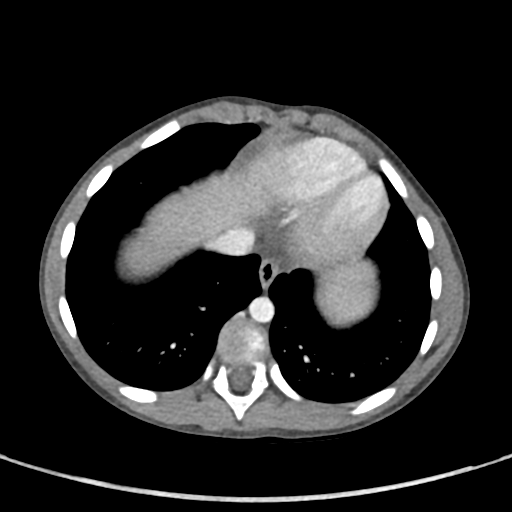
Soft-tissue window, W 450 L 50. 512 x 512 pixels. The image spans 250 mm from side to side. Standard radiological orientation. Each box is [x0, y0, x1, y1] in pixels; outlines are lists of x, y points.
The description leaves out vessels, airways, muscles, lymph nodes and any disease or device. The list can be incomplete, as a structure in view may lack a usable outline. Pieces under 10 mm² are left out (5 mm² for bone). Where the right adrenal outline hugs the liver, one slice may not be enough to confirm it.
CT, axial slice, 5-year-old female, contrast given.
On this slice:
Spinal canal: [229, 364, 253, 389]. Right lung at outline 195,124 252,124 258,128 258,133 225,164 210,167 192,179 178,183 152,201 133,224 120,228 107,260 109,280 123,291 143,290 199,252 234,258 255,255 259,259 257,279 261,290 222,323 213,352 196,379 174,389 139,387 115,377 86,350 66,296 68,257 82,215 92,197 110,177 143,150. The left lung is at outline 389,185 415,221 427,253 429,315 419,348 407,366 376,391 348,401 311,399 286,380 272,352 270,327 276,315 276,304 270,296 270,287 281,274 289,276 301,272 309,280 309,299 313,310 326,328 342,334 366,323 380,307 384,293 384,270 372,250 392,207. Heart at outline 314,136 342,142 363,157 381,180 386,209 378,230 365,245 333,263 312,266 287,261 269,247 246,196 244,179 250,165 268,150 290,140. Esophagus at [260, 260, 277, 288]. Liver at outline 245,164 242,187 254,216 252,226 237,226 218,233 145,277 129,278 122,274 119,260 126,242 164,199 214,176 231,173; [260, 132, 285, 152]; outline 353,256 358,256 367,260 372,265 375,271 375,276 373,277 366,273 353,271 332,272 320,276 316,271 319,268 336,264. Spleen at outline 342,273 356,273 369,276 376,283 377,294 372,307 366,314 348,324 333,325 327,321 320,311 316,285 319,280 326,276. Bones: [59, 297, 75, 337]; [60, 222, 74, 257]; [86, 165, 112, 196]; [120, 387, 156, 402]; outline 172,121 175,121 178,124 179,128 177,130 156,143 146,147 141,146 148,136; [204, 366, 211, 379]; outline 254,362 260,362 263,364 265,368 265,379 267,385 245,409 243,415 239,419 236,416 232,407 215,389 214,380 218,375 220,368 223,366 226,371 228,391 234,396 246,396 252,390 252,383 255,377 254,372 256,370; [248, 332, 263, 350]; outline 274,364 277,365 279,373 282,378 298,396 298,399 294,399 287,395 274,382 270,373 272,366; outline 389,388 393,388 394,392 386,401 365,412 352,413 362,402 369,397; [380, 160, 406, 197]; [417, 216, 433, 248]; [421, 321, 437, 353]; [430, 268, 441, 298]. Skin surface: outline 225,96 319,106 355,120 382,140 403,162 434,201 455,238 469,287 468,315 461,339 445,366 423,391 395,412 366,427 311,441 229,439 157,427 122,411 92,389 69,363 47,324 39,288 41,256 50,226 74,186 98,159 140,128 178,109.